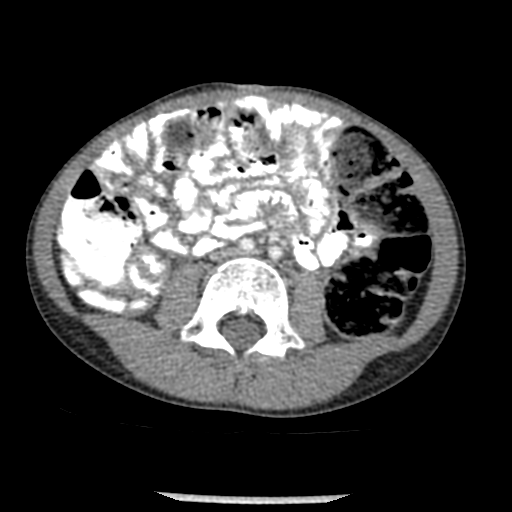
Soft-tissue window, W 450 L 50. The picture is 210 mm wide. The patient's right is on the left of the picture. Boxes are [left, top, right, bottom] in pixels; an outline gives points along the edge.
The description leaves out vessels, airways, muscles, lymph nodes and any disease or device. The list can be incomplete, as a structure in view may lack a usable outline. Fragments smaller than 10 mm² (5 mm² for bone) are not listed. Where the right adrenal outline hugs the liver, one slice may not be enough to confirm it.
Axial CT image, boy, 6 years old, with intravenous and oral contrast.
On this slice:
The large intestine is at outline 88,164 98,167 128,194 145,234 167,259 168,273 161,295 145,313 117,315 93,309 80,301 64,280 56,244 57,222 74,178; [163, 118, 198, 151]; outline 350,123 369,128 400,156 417,182 433,230 429,271 401,321 387,335 365,341 350,341 339,336 325,317 320,297 326,277 345,261 368,251 377,240 375,233 342,204 334,186 331,145 341,129. Small intestine at outline 248,95 292,102 346,121 328,146 331,187 339,205 371,232 372,241 367,248 324,269 306,270 297,265 290,244 283,235 261,230 200,258 174,257 162,249 145,229 128,191 92,160 115,139 148,118. Skeleton at outline 246,257 270,266 283,281 287,321 303,342 303,347 290,346 282,357 256,350 247,353 267,333 267,327 252,309 241,313 239,307 226,312 215,324 217,331 233,349 232,354 223,348 206,347 182,339 181,332 193,318 206,285 217,269 228,261. Outer skin contour: outline 204,83 289,85 329,94 401,136 421,154 443,182 463,235 463,290 451,324 437,348 415,371 395,385 353,405 306,417 259,417 184,407 144,395 99,372 69,350 46,324 32,296 26,269 28,229 44,191 81,147 107,126 164,95.